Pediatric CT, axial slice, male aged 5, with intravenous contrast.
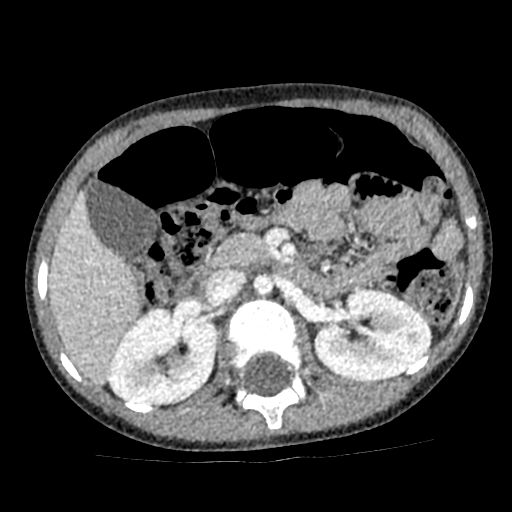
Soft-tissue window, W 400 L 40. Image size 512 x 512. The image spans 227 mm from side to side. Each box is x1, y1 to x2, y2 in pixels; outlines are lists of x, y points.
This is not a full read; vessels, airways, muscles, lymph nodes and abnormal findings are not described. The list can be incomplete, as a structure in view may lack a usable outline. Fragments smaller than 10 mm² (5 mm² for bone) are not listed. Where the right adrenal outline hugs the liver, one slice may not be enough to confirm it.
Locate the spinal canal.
Outline [264, 351, 278, 355, 290, 364, 293, 369, 293, 379, 291, 382, 280, 391, 268, 395, 247, 391, 243, 388, 241, 383, 241, 371, 244, 365, 254, 354].
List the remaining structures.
Liver: outline [80, 191, 90, 233, 108, 253, 125, 265, 138, 292, 137, 317, 116, 342, 103, 383, 89, 378, 69, 354, 51, 303, 49, 270, 52, 250, 62, 222]; 19.6 cm²
Gallbladder: outline [91, 179, 119, 190, 157, 215, 158, 226, 154, 237, 135, 257, 129, 260, 121, 259, 107, 250, 92, 233, 86, 219, 82, 197, 84, 187]; 8.0 cm²
Large intestine: outline [278, 104, 320, 107, 325, 115, 326, 107, 334, 106, 389, 120, 435, 159, 449, 182, 446, 186, 419, 192, 368, 170, 354, 173, 342, 185, 325, 184, 323, 177, 304, 181, 291, 189, 283, 186, 257, 189, 229, 181, 229, 184, 257, 198, 257, 213, 233, 213, 229, 230, 209, 248, 201, 265, 186, 280, 178, 301, 142, 309, 139, 287, 128, 263, 141, 255, 156, 238, 162, 208, 150, 207, 97, 177, 95, 171, 131, 143, 156, 130, 175, 126, 205, 127, 232, 110]; outline [423, 246, 429, 246, 442, 260, 461, 257, 465, 262, 465, 273, 457, 305, 451, 319, 442, 328, 432, 325, 405, 300, 379, 284, 395, 260]; 67.1 cm²
Right kidney: outline [158, 307, 170, 313, 172, 331, 169, 341, 157, 354, 156, 363, 161, 368, 182, 363, 187, 353, 186, 327, 196, 319, 207, 318, 216, 326, 211, 372, 195, 392, 180, 401, 161, 405, 126, 401, 115, 393, 108, 378, 112, 356, 126, 332]; 13.9 cm²
Duodenum: outline [209, 263, 212, 263, 218, 269, 212, 273, 205, 282, 204, 299, 185, 298, 184, 289, 186, 284, 195, 274]; x1=240 y1=260 x2=276 y2=272; 1.7 cm²
Pancreas: outline [246, 232, 257, 234, 264, 239, 273, 252, 272, 259, 268, 262, 249, 265, 216, 265, 213, 262, 213, 259, 220, 245, 228, 237]; 3.1 cm²
Small intestine: outline [361, 172, 377, 174, 417, 194, 452, 188, 465, 244, 458, 254, 444, 258, 430, 243, 424, 243, 394, 257, 378, 278, 376, 287, 361, 286, 337, 300, 316, 301, 273, 271, 282, 256, 298, 253, 295, 239, 283, 224, 275, 223, 258, 231, 238, 227, 234, 221, 238, 216, 266, 216, 275, 206, 272, 194, 278, 190, 291, 191, 316, 181, 325, 186, 345, 187]; 33.1 cm²
Left kidney: outline [362, 288, 378, 290, 401, 300, 426, 322, 431, 331, 430, 344, 422, 356, 392, 377, 375, 380, 344, 377, 326, 367, 316, 353, 316, 333, 330, 326, 341, 328, 354, 345, 363, 343, 371, 335, 373, 321, 369, 317, 352, 314, 346, 302, 354, 291]; 13.4 cm²
Bones: x1=37 y1=261 x2=47 y2=298; x1=60 y1=354 x2=80 y2=380; x1=126 y1=402 x2=151 y2=412; outline [252, 302, 274, 302, 289, 314, 293, 321, 295, 334, 292, 344, 298, 352, 297, 368, 271, 350, 257, 351, 243, 365, 236, 364, 234, 360, 239, 353, 237, 349, 239, 346, 229, 337, 230, 321, 240, 307]; outline [296, 375, 301, 382, 304, 395, 303, 397, 299, 396, 295, 403, 292, 403, 283, 409, 281, 413, 281, 425, 278, 428, 271, 429, 268, 426, 266, 418, 261, 412, 251, 408, 246, 409, 242, 405, 242, 402, 237, 400, 239, 391, 244, 391, 246, 395, 255, 394, 262, 397, 273, 397, 283, 390, 291, 388]; x1=407 y1=356 x2=427 y2=373; x1=459 y1=287 x2=472 y2=323; x1=466 y1=216 x2=475 y2=228
Skin surface: outline [289, 83, 342, 85, 402, 98, 428, 113, 456, 143, 475, 174, 491, 229, 491, 280, 479, 325, 454, 365, 420, 400, 395, 418, 366, 431, 309, 444, 227, 453, 168, 450, 122, 435, 93, 418, 66, 394, 49, 371, 34, 339, 26, 304, 25, 271, 28, 247, 40, 209, 60, 174, 82, 146, 103, 126, 125, 112, 181, 94]